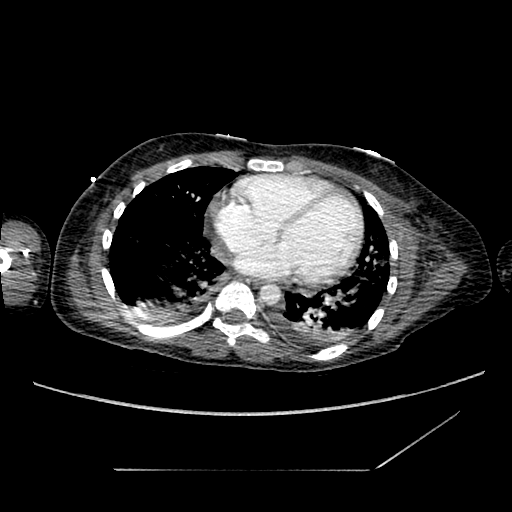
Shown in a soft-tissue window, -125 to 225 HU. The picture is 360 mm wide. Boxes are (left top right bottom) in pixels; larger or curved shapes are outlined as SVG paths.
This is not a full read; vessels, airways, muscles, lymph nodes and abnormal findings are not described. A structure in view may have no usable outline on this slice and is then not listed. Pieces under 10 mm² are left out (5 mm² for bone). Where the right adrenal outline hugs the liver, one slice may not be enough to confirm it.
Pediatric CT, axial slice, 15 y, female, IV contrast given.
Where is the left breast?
Outline M324 145L355 148L390 161L413 180L416 187L414 198H402L387 191L370 179L326 162L319 155V149Z.
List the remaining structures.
- Right lung: outline M197 166L222 167L237 173L213 195L204 213L203 235L210 255L222 267L221 272L209 280H202L192 293L172 285L169 294L138 299L133 304L125 303L118 295L109 268V251L118 220L127 205L146 186L168 174Z
- Right breast: outline M175 133L207 134L216 139V144L210 149L193 151L165 159L128 176L119 174L118 163L128 152L149 140Z
- Heart: outline M270 172L299 174L331 182L348 191L357 202L362 215V238L352 264L338 279L307 285L252 275L226 265L211 250L205 233V214L214 196L236 179Z
- Vertebral canal: (226 309 243 323)
- Esophagus: (251 277 264 285)
- Left lung: outline M366 206L374 210L387 237L389 250L387 284L377 306L362 325L335 329L326 322L327 316L330 311L336 310L339 304H343L346 296L353 291L352 289L345 291L339 287V284L351 276L358 266L357 261L365 242L364 207Z
- Bone: (1 248 11 272); (102 230 111 248); outline M104 268L107 270L113 283V297L108 292L102 277V270Z; (114 202 124 217); (125 310 131 318); (134 182 144 194); (134 308 146 318); outline M208 304H210L212 308L209 317L199 325L179 334L167 337H154L143 333L140 331L138 327L139 325H150L153 327L178 326L200 316L205 311Z; (167 160 191 172); outline M217 318L223 324L232 326L238 325L240 327V332L244 329L246 324H249L254 329L265 333L268 339L266 341H262L252 335L243 333L235 337L234 343L230 344L228 341L229 336L214 325V321Z; (216 283 256 317); (249 160 283 171); outline M337 345H344L346 348L335 357L328 359H316L312 357L322 350Z; (365 192 383 215); (368 309 383 329); (388 277 397 293); (390 241 397 258)
- Body surface (skin): outline M182 132L223 134L262 144H333L375 152L394 162L462 214L491 253L510 242V281L497 283L479 301L455 309L422 327L386 355L312 373L197 365L121 347L71 329L46 305L27 315H12L1 296V221L10 214H20L53 239L80 195L115 160L143 142Z